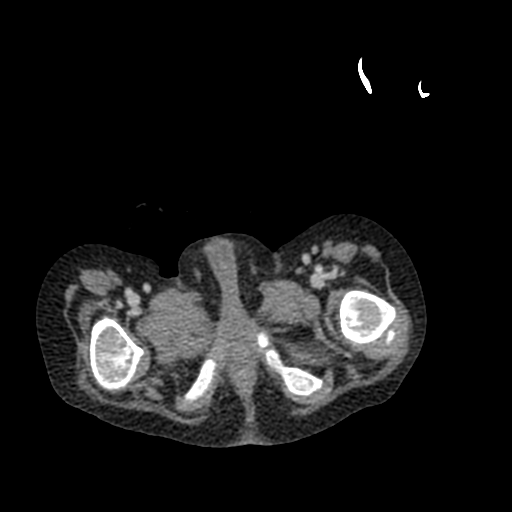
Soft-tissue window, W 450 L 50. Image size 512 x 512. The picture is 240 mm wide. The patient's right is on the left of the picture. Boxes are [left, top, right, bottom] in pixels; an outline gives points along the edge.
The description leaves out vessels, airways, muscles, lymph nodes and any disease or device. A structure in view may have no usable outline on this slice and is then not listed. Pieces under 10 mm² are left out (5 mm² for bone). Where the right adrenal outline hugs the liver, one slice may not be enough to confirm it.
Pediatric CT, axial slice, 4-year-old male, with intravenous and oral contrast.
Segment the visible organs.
Rectum: outline 236,364 246,364 254,368 257,372 255,383 252,389 247,394 239,393 235,391 231,386 228,371 230,367
Upper right femur: outline 104,319 110,319 115,322 142,352 135,363 131,377 124,386 118,388 104,387 97,380 91,365 92,329 98,322
Upper left femur: outline 352,291 376,296 394,308 395,314 393,319 376,339 360,342 347,337 343,333 340,307 344,297
Remaining bones: outline 207,360 211,360 215,364 212,370 213,373 211,379 207,387 200,395 194,399 186,398 186,395 198,379 202,367; [258, 334, 267, 347]; outline 269,350 273,350 276,353 277,358 282,366 288,368 297,368 321,380 320,387 307,395 297,394 290,391 280,371 268,362 266,352
Body surface (skin): outline 338,214 367,218 389,232 411,260 423,293 426,324 421,348 399,386 383,401 295,441 207,447 112,425 71,405 54,388 38,340 36,305 46,274 68,251 87,244 103,244 135,252 170,268 192,243 207,236 240,233 269,244 279,244 312,224